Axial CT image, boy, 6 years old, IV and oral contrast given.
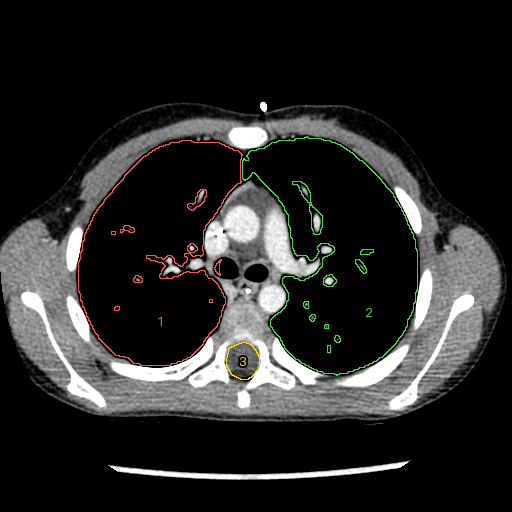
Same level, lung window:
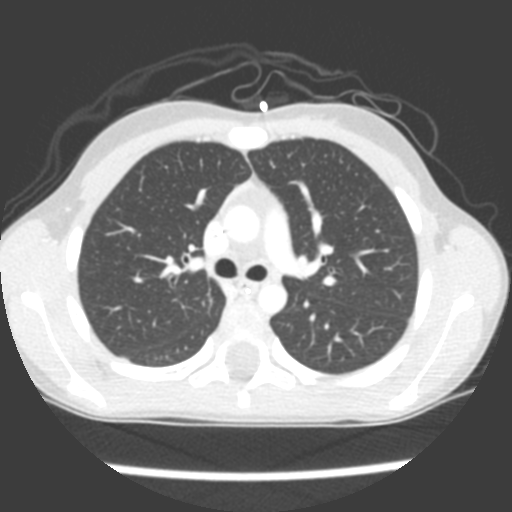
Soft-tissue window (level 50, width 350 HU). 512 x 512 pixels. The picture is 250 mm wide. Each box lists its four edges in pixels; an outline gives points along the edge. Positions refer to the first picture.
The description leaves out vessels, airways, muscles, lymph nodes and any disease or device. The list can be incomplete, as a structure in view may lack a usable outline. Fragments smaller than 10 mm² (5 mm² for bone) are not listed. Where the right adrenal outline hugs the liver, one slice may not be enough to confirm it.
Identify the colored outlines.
1: right lung
2: left lung
3: spinal canal
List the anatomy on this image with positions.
Right lung: outline (181, 140) (219, 142) (238, 150) (242, 154) (241, 182) (227, 194) (205, 226) (201, 256) (185, 253) (187, 260) (182, 266) (175, 263) (170, 255) (164, 259) (154, 255) (146, 257) (165, 265) (159, 275) (161, 278) (204, 270) (218, 284) (225, 304) (217, 326) (190, 357) (170, 365) (140, 365) (127, 357) (115, 355) (94, 332) (80, 300) (78, 261) (84, 234) (94, 213) (124, 175) (155, 148) with a hole (201, 189) (206, 191) (204, 200) (192, 210) (187, 205) (195, 202); left=214, top=259, right=221, bottom=275
Spinal canal: left=226, top=342, right=259, bottom=379
Esophagus: left=237, top=280, right=256, bottom=300
Left lung: outline (306, 136) (340, 144) (381, 179) (401, 207) (417, 250) (415, 302) (402, 335) (376, 361) (337, 375) (317, 371) (295, 359) (270, 326) (270, 319) (288, 299) (282, 278) (293, 276) (303, 280) (311, 276) (322, 265) (322, 258) (334, 248) (321, 243) (313, 260) (305, 255) (297, 256) (292, 248) (288, 215) (278, 198) (253, 172) (247, 179) (242, 178) (242, 160) (248, 159) (246, 155) (250, 150) (278, 140) with a hole (293, 181) (300, 181) (307, 187) (309, 202) with a hole (310, 205) (322, 216) (318, 234) (311, 227) with a hole (330, 274) (336, 281) (327, 286) (323, 279)
Skeleton: outline (26, 291) (35, 293) (40, 297) (50, 331) (64, 358) (72, 369) (86, 383) (99, 393) (105, 402) (104, 406) (100, 406) (86, 397) (74, 394) (67, 388) (71, 381) (71, 374) (55, 350) (49, 338) (46, 325) (40, 314) (33, 308) (27, 306) (22, 301) (21, 295); left=66, top=229, right=81, bottom=269; outline (69, 297) (71, 297) (76, 302) (85, 317) (88, 325) (87, 330) (89, 338) (87, 340) (85, 340) (78, 333) (72, 322) (67, 306) (67, 299); outline (209, 338) (212, 340) (211, 355) (206, 361) (180, 379) (164, 379) (159, 381) (141, 380) (121, 374) (113, 368) (115, 363) (148, 368) (164, 368) (174, 366) (190, 359) (197, 354); outline (225, 343) (226, 345) (224, 354) (224, 365) (228, 374) (227, 380) (225, 381) (220, 379) (212, 379) (201, 386) (194, 386) (190, 382) (189, 378) (208, 366) (215, 359) (216, 352) (220, 346); left=229, top=127, right=266, bottom=147; left=238, top=391, right=249, bottom=407; outline (256, 341) (262, 342) (267, 348) (269, 361) (272, 365) (293, 377) (293, 386) (286, 389) (270, 382) (264, 382) (254, 387) (249, 386) (260, 364) (260, 352) (259, 348) (255, 343); outline (276, 338) (285, 352) (291, 358) (314, 372) (312, 383) (304, 383) (291, 370) (276, 360) (272, 354) (272, 345); outline (403, 346) (405, 346) (407, 350) (402, 360) (387, 375) (380, 380) (365, 386) (347, 385) (345, 383) (350, 379) (364, 373) (372, 366); outline (465, 294) (469, 294) (473, 297) (473, 303) (467, 309) (458, 313) (452, 320) (437, 355) (417, 383) (417, 397) (414, 401) (407, 405) (403, 405) (396, 409) (391, 408) (390, 402) (396, 396) (400, 395) (406, 390) (425, 367) (442, 337) (453, 303) (460, 296); outline (396, 189) (402, 190) (411, 199) (418, 209) (421, 220) (421, 227) (418, 231) (415, 231) (413, 229) (396, 195); left=415, top=271, right=432, bottom=326
Outer skin contour: outline (170, 102) (197, 102) (237, 111) (299, 104) (339, 104) (369, 112) (396, 130) (416, 153) (440, 191) (488, 233) (509, 273) (509, 289) (499, 317) (469, 373) (438, 400) (397, 419) (380, 423) (331, 421) (242, 425) (179, 417) (100, 419) (76, 411) (42, 390) (22, 359) (1, 302) (1, 233) (49, 197) (69, 176) (89, 146) (109, 127) (135, 112)